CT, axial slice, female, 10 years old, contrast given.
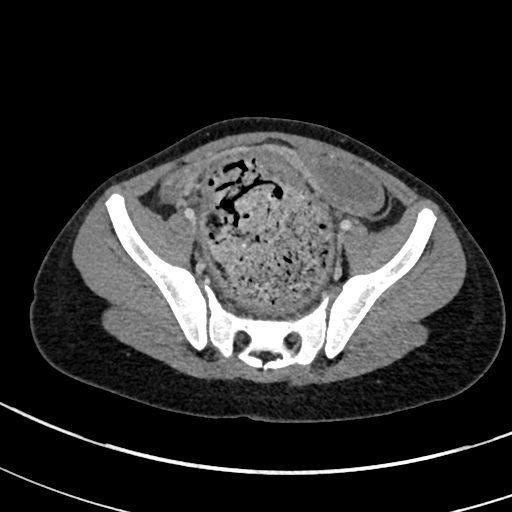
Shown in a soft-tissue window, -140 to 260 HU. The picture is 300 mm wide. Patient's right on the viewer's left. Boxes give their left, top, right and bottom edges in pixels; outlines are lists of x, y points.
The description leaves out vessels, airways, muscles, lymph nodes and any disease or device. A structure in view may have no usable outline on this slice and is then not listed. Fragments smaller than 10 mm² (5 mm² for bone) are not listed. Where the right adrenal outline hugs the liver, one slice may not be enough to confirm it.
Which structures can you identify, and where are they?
- Large intestine: left=158, top=164, right=200, bottom=204
- Urinary bladder: outline (300, 150) (348, 162) (371, 172) (383, 186) (384, 197) (381, 206) (371, 213) (359, 214) (337, 203) (320, 185) (300, 154)
- Rectum: outline (251, 150) (269, 151) (281, 156) (319, 196) (331, 219) (334, 259) (329, 280) (313, 302) (286, 315) (257, 315) (229, 303) (215, 288) (200, 247) (198, 186) (205, 168) (224, 156)
- Uterus and cervix: outline (265, 143) (284, 146) (294, 151) (302, 160) (319, 187) (315, 188) (279, 152) (270, 149) (261, 149) (254, 147) (259, 144)
- Bones: outline (115, 193) (124, 199) (128, 217) (144, 243) (160, 259) (188, 271) (193, 277) (206, 306) (206, 343) (202, 348) (196, 348) (189, 341) (156, 283) (131, 257) (119, 240) (106, 206) (106, 202); outline (424, 208) (431, 210) (436, 219) (416, 262) (376, 298) (333, 357) (326, 354) (325, 337) (306, 364) (294, 362) (278, 368) (264, 368) (271, 361) (281, 360) (283, 355) (266, 348) (251, 349) (247, 355) (261, 361) (261, 366) (255, 367) (239, 357) (252, 340) (245, 330) (234, 332) (228, 356) (213, 343) (209, 331) (211, 310) (205, 286) (227, 313) (254, 321) (295, 322) (311, 314) (327, 298) (324, 309) (327, 330) (332, 305) (344, 284) (356, 275) (378, 270) (391, 260) (407, 241) (418, 214) with a hole (292, 330) (302, 337) (301, 350) (294, 357) (282, 345) (283, 337)
- Skin surface: outline (248, 116) (300, 120) (346, 134) (422, 180) (450, 205) (489, 261) (505, 306) (506, 322) (501, 347) (489, 368) (471, 386) (448, 399) (376, 419) (290, 427) (247, 419) (195, 419) (158, 411) (68, 377) (41, 355) (29, 324) (34, 281) (49, 247) (83, 202) (113, 175) (196, 130) (222, 120)